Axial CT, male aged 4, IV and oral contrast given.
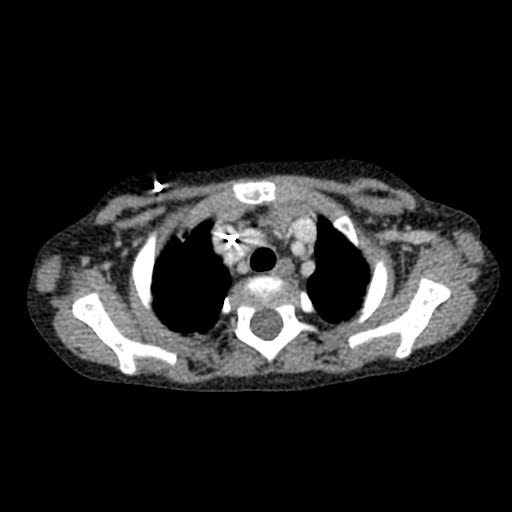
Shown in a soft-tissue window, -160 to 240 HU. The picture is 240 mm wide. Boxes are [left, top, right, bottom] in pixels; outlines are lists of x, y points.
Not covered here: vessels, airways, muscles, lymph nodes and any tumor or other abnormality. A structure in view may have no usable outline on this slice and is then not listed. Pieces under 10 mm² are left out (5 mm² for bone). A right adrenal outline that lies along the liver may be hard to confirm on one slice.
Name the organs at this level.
Right lung, spinal canal, esophagus and left lung.
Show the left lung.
Outline 321,220 326,220 356,250 366,267 367,281 362,294 358,297 359,303 347,317 338,321 324,318 314,305 308,291 308,281 317,267 316,244 318,225.
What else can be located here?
Right lung: outline 207,222 210,226 205,241 213,256 227,271 229,286 217,316 209,327 203,331 176,330 163,320 156,309 154,270 169,246 175,242 183,244 200,225
Spinal canal: outline 263,309 268,309 277,312 281,317 282,327 271,339 264,339 256,335 251,328 251,319 253,315 256,312
Esophagus: [279, 257, 294, 276]
Bones: outline 93,293 97,295 104,311 124,338 143,345 154,346 174,354 175,361 171,363 153,355 134,354 132,356 134,370 131,373 124,372 120,367 120,360 115,351 87,323 76,317 72,311 73,305 77,300; outline 152,237 154,239 154,257 150,274 149,298 146,306 143,303 136,289 133,277 133,268 138,255; [223, 300, 229, 311]; outline 256,182 269,182 273,184 273,199 262,200 256,203 249,203 241,201 236,196 236,193 234,191 235,185; outline 284,305 293,306 293,314 297,321 308,327 301,329 270,359 237,336 236,330 239,319 238,309 245,306 253,309 253,313 249,320 250,331 264,341 273,340 284,326 282,317 277,309; [248, 278, 281, 293]; [301, 293, 310, 310]; [334, 216, 357, 243]; outline 423,278 447,288 449,290 449,296 433,309 427,324 414,338 406,355 401,357 396,355 397,349 402,341 402,335 399,332 373,336 353,347 350,345 349,339 352,336 376,329 403,315 409,309 420,286 420,281; outline 379,262 382,263 386,272 385,290 377,307 370,315 361,321 360,319 364,313 363,310 365,307 365,302 368,296 374,272
Skin surface: outline 330,158 361,160 379,166 424,196 464,212 477,224 498,265 497,289 472,331 442,357 407,371 305,390 183,391 107,382 82,375 55,353 34,325 27,305 27,288 37,254 51,237 83,216 119,182 137,174 162,170